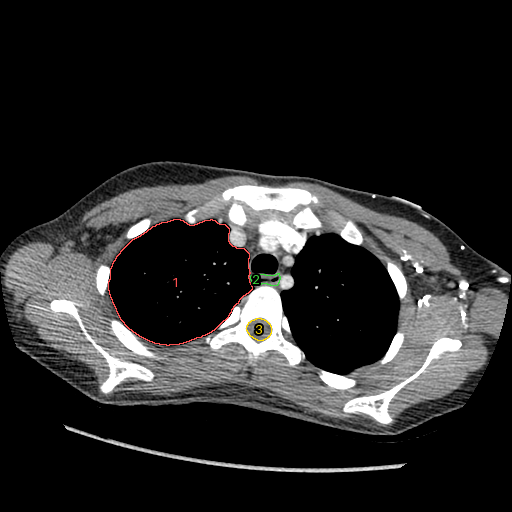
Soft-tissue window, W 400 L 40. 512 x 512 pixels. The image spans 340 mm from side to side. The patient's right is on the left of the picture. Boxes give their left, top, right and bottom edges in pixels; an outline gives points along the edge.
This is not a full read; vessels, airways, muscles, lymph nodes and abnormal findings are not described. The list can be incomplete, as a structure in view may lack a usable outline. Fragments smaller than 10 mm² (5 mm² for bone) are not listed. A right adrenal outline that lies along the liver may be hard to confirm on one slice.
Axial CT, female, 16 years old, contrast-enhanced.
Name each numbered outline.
1: right lung
2: esophagus
3: spinal canal
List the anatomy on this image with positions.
Right lung: outline (173, 219) (190, 225) (210, 219) (225, 224) (229, 228) (229, 242) (249, 253) (248, 277) (252, 289) (211, 332) (183, 343) (166, 345) (149, 341) (124, 324) (110, 297) (108, 281) (113, 261) (132, 239) (156, 224); 60.3 cm²
Spinal canal: left=246, top=318, right=271, bottom=340
Esophagus: left=250, top=273, right=280, bottom=285; 1.4 cm²
Left lung: outline (327, 234) (334, 234) (374, 257) (387, 273) (398, 303) (395, 332) (385, 352) (374, 361) (344, 373) (320, 367) (306, 356) (292, 332) (282, 304) (282, 293) (291, 290) (296, 283) (292, 274) (296, 257) (311, 238); 51.8 cm²
Bones: outline (58, 299) (64, 299) (74, 303) (85, 332) (104, 351) (120, 361) (144, 367) (152, 373) (152, 377) (146, 380) (134, 376) (128, 376) (122, 379) (109, 391) (104, 392) (101, 387) (110, 374) (110, 367) (108, 362) (92, 342) (87, 338) (79, 322) (71, 314) (65, 311) (55, 312) (50, 307) (50, 304) (54, 300); left=96, top=266, right=109, bottom=293; outline (113, 321) (119, 322) (152, 355) (142, 355) (126, 347) (114, 333) (111, 325); outline (143, 220) (149, 220) (149, 225) (147, 228) (133, 237) (128, 237) (128, 231) (133, 226); left=187, top=210, right=196, bottom=222; outline (260, 287) (270, 287) (279, 296) (281, 316) (286, 319) (289, 328) (288, 331) (281, 326) (281, 335) (300, 351) (300, 360) (293, 365) (276, 349) (268, 349) (255, 356) (239, 342) (228, 342) (215, 349) (207, 339) (209, 338) (211, 341) (222, 331) (235, 327) (240, 322) (239, 319) (225, 327) (221, 326) (236, 307) (241, 311) (252, 292) with a hole (255, 317) (265, 318) (272, 327) (271, 335) (260, 343) (256, 343) (246, 332) (246, 324); left=222, top=185, right=311, bottom=211; left=229, top=203, right=246, bottom=225; left=293, top=208, right=320, bottom=228; left=320, top=372, right=354, bottom=389; left=341, top=222, right=361, bottom=243; outline (443, 337) (457, 339) (461, 345) (457, 350) (446, 350) (438, 357) (433, 358) (421, 373) (394, 394) (387, 407) (387, 413) (391, 419) (390, 421) (382, 423) (368, 413) (362, 411) (353, 413) (344, 410) (345, 405) (350, 400) (383, 393) (412, 376) (423, 365) (434, 343); outline (398, 333) (402, 334) (403, 339) (399, 349) (389, 361) (382, 363) (382, 360) (385, 357) (395, 335); outline (390, 265) (392, 265) (398, 271) (405, 282) (405, 292) (403, 296) (400, 295) (390, 274)
Skin surface: outline (160, 161) (274, 176) (308, 177) (407, 200) (442, 222) (472, 249) (499, 266) (510, 277) (510, 296) (491, 354) (467, 398) (452, 411) (410, 431) (379, 437) (331, 429) (229, 403) (106, 405) (80, 393) (32, 359) (14, 338) (1, 296) (1, 251) (23, 232) (60, 215) (112, 176) (133, 166)